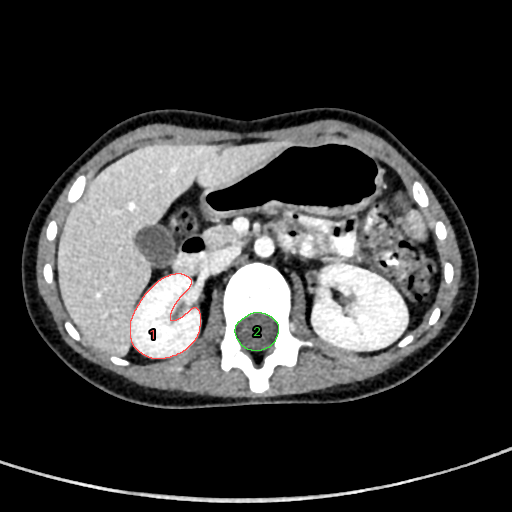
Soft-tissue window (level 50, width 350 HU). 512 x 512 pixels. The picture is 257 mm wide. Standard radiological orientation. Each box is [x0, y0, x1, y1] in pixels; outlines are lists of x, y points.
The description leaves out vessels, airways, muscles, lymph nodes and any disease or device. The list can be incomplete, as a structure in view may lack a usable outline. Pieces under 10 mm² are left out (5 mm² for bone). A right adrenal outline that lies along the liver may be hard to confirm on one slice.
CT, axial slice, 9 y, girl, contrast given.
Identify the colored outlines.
1: right kidney
2: vertebral canal
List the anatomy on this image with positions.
Vertebral canal: outline 253,312 265,313 271,316 278,324 278,333 275,341 269,347 261,350 251,350 245,348 240,344 234,332 237,322
Liver: outline 277,140 289,142 234,179 210,187 203,187 195,181 172,201 158,221 140,225 133,231 132,243 151,267 151,275 129,317 128,351 125,355 115,356 90,342 70,316 58,281 62,231 71,210 90,183 109,166 144,146 243,146
Gallbladder: outline 148,224 157,224 165,228 173,239 175,251 173,258 167,265 153,265 139,252 134,245 134,233 139,228
Spleen: outline 396,190 402,191 421,214 429,233 428,238 425,242 421,243 416,240 398,213 392,197 393,192
Stomach: outline 320,140 359,146 375,159 381,171 382,186 373,201 342,215 283,207 260,208 221,218 203,213 200,197 205,190 239,178 286,146
Pancreas: outline 223,225 231,226 241,237 237,241 228,245 216,245 214,241 215,235 218,229
Duodenum: outline 217,224 221,224 213,236 213,243 216,248 204,255 200,262 199,273 197,275 190,275 180,271 174,271 172,269 171,263 181,243 186,238 196,234 200,234 205,229
Small bowel: outline 276,208 328,217 358,215 360,223 356,233 356,256 305,257 285,250 278,243 260,212 263,209
Large bowel: outline 182,206 189,208 194,213 199,223 199,229 194,233 191,233 183,238 177,239 169,228 169,220 171,215; outline 379,200 388,202 393,207 413,239 436,264 427,297 422,302 410,300 395,284 370,267 358,253 357,235 360,225 368,209
Right kidney: outline 175,273 188,276 191,284 174,305 170,319 175,320 196,307 200,313 199,332 195,340 182,352 165,358 151,358 133,346 130,338 130,320 144,294 158,280
Left kidney: outline 333,263 346,263 373,272 396,289 408,313 407,325 399,337 380,348 356,351 334,345 314,330 311,315 318,276 324,266
Bone: [43, 264, 52, 282]; [46, 221, 57, 240]; [65, 322, 79, 339]; [68, 176, 85, 202]; [111, 357, 127, 365]; outline 252,263 271,266 282,276 289,290 289,332 297,340 311,344 303,343 298,347 292,366 276,365 267,379 267,389 262,392 251,390 249,378 240,368 231,367 226,371 221,366 221,344 226,329 223,307 226,287 240,268 with a hole 254,312 271,316 279,326 275,349 258,370 239,350 234,333 236,324; [399, 335, 412, 346]; [413, 182, 428, 206]; [429, 308, 439, 324]; [435, 222, 446, 239]; [444, 263, 453, 283]
Body surface (skin): outline 310,108 349,110 379,123 435,175 455,202 473,242 478,281 473,309 452,342 402,383 374,395 335,403 188,409 150,407 111,395 66,365 34,326 22,287 22,251 30,220 65,169 107,130 144,112 183,109 250,119